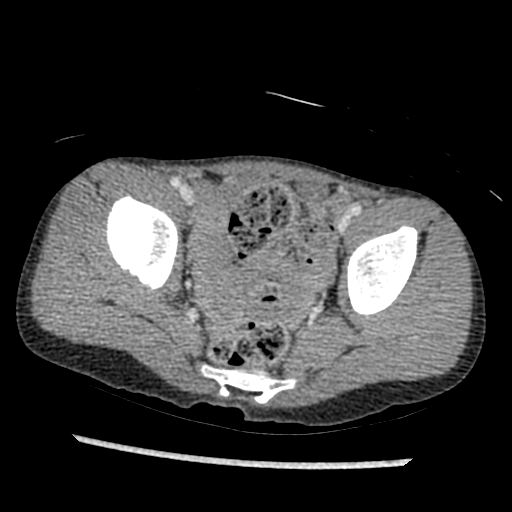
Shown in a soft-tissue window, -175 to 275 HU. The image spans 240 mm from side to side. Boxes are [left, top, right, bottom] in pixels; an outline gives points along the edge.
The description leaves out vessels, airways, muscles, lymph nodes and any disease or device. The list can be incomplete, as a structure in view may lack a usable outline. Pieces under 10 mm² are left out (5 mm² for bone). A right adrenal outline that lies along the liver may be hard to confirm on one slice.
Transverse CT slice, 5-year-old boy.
Anatomy:
| Organ or tissue | Where |
|---|---|
| Rectum | outline 246,316 276,318 287,326 290,334 289,346 276,363 266,367 234,367 220,365 211,358 206,337 211,321 217,318 |
| Large intestine | outline 264,178 276,178 301,186 335,188 351,198 350,205 337,222 329,276 313,302 290,315 252,314 242,309 229,274 229,254 223,230 226,208 240,187 |
| Bones | outline 126,196 162,211 176,228 174,262 166,280 154,289 143,284 127,269 123,269 114,259 107,242 109,213 114,203; outline 204,365 220,370 237,370 250,374 263,372 266,377 273,380 283,381 293,379 295,380 295,383 293,387 282,389 275,393 266,402 260,403 255,400 255,397 260,396 263,393 262,391 243,389 228,383 223,385 228,394 226,396 222,395 220,393 222,386 213,377 208,377 203,374 201,369; outline 402,226 412,227 417,232 416,255 408,278 396,298 387,307 372,314 360,314 352,307 348,294 347,266 350,257 363,243 394,232 |
| Skin surface | outline 238,155 300,160 357,178 413,190 436,202 451,216 477,262 485,302 481,348 459,383 430,399 346,423 328,426 261,423 222,407 181,407 116,389 53,364 26,345 16,318 18,283 38,222 61,187 86,168 110,158 181,159 |